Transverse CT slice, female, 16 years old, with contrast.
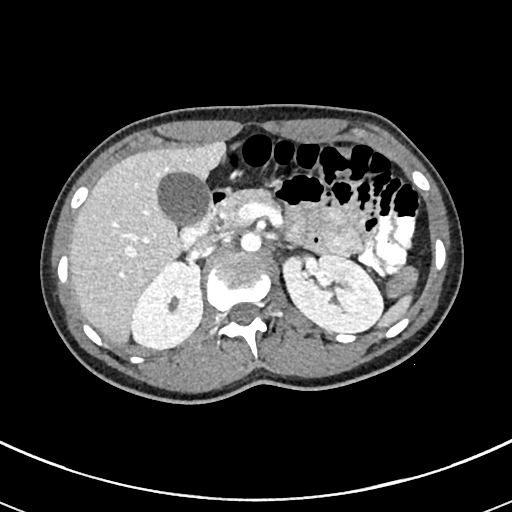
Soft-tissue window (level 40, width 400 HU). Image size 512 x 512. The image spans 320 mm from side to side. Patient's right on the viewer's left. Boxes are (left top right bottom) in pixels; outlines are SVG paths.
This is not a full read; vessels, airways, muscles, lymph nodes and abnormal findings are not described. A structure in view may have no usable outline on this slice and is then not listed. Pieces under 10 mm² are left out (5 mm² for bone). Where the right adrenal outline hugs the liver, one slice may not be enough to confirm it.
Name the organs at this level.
Liver, right kidney, gallbladder, duodenum, pancreas, spinal canal, large intestine, stomach, small intestine, left kidney and spleen.
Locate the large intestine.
At (229 152 240 169); outline M254 133L266 134L281 140L339 147L365 144L387 157L391 166L366 179L336 180L328 186L317 172L306 171L294 165L287 167L273 162L255 168L246 164L242 159V144Z; (383 265 419 300).
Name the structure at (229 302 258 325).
Spinal canal.
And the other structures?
Liver: outline M215 142H223L225 151L205 179L191 171L176 170L158 181L155 198L160 210L176 227L179 254L166 263L139 294L131 310L127 342L116 344L109 341L86 319L72 281L70 246L80 210L99 179L118 162L142 152L186 149Z; (230 141 241 150)
Right kidney: outline M176 261L185 265L197 264L199 267V286L203 302L201 320L179 345L168 349H152L134 338L132 313L144 290L165 266Z
Gallbladder: (157 172 209 225)
Duodenum: outline M220 187H228L231 191V197L217 211L210 231L201 237L189 249L184 250L180 242V230L183 227L195 225L206 215L210 206L212 191Z
Pancreas: outline M248 188L266 189L277 202L280 208L278 210L263 201H251L245 203L237 209V216L240 222L239 227L218 232L214 231V224L220 209L233 197V193L235 191Z
Stomach: (235 176 254 188)
Small intestine: outline M388 170L414 186L420 196L407 261L396 273L383 278L373 267L361 263L356 253L349 257L334 252L318 254L285 239L282 230L284 209L273 191L291 174H315L326 187H330L337 181L362 182Z
Left kidney: outline M328 254L347 258L357 264L378 288L383 307L378 319L369 328L349 333L330 331L309 319L293 302L283 274L285 262L290 257H296L304 264L309 275H315L319 271V258Z
Spleen: outline M408 294L413 295L405 312L395 322L385 327L375 328L374 326L387 310L398 300Z
Bones: (58 256 67 281); (72 188 87 207); (84 326 101 344); (132 358 142 362); outline M263 274L268 277L270 283L269 289L266 294L259 301L262 304L261 305L251 301H240L235 303L225 311H221L212 305L208 300L207 284L214 275L220 280L226 282L227 287L231 290L241 287L251 288Z; outline M257 317L265 324L266 328L264 331L257 330L255 332V345L257 351L256 355H254L243 336L236 335L231 337L225 333L219 332L222 328L232 322L241 326H247Z; (336 334 354 342); (386 319 407 337); (413 172 429 189); (435 240 445 268)
Skin surface: outline M255 104H314L364 110L387 119L412 142L444 182L461 228L463 269L449 311L427 341L401 363L371 377L330 389L305 391L260 385L208 403L180 404L136 395L106 382L84 366L64 343L50 318L42 294V241L60 191L77 166L98 145L132 122L182 108Z